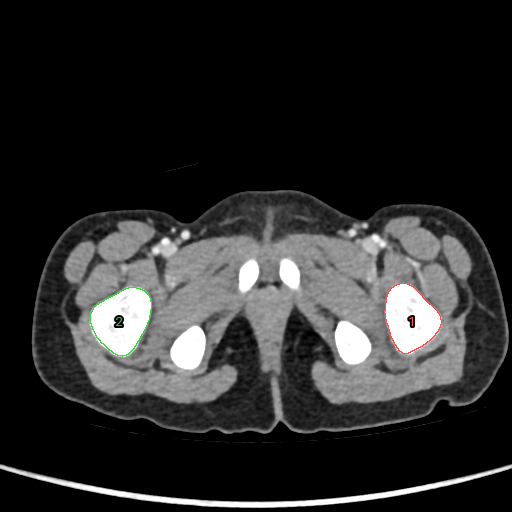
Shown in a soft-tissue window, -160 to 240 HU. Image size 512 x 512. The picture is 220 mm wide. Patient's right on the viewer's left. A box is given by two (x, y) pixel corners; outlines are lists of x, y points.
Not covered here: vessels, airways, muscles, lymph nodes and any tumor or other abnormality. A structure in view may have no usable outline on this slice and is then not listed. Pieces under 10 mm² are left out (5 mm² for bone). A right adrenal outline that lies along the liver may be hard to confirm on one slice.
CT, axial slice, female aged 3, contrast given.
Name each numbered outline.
1: upper left femur
2: upper right femur
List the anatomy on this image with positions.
Upper right femur: outline (128, 287) (144, 290) (150, 297) (151, 309) (147, 325) (136, 345) (128, 354) (122, 356) (113, 353) (96, 337) (90, 323) (90, 313) (96, 304)
Upper left femur: outline (399, 283) (407, 283) (413, 286) (437, 310) (441, 319) (440, 327) (435, 335) (422, 346) (408, 353) (402, 353) (394, 344) (384, 313) (387, 293) (391, 287)
Remaining bones: (171, 327)-(205, 369); (240, 261)-(257, 289); (280, 260)-(299, 287); (336, 322)-(370, 363)
Body surface (skin): outline (252, 190) (303, 192) (349, 216) (368, 214) (398, 204) (427, 204) (445, 208) (464, 218) (483, 241) (510, 310) (510, 355) (489, 386) (469, 403) (445, 407) (393, 425) (333, 433) (280, 430) (232, 434) (186, 433) (142, 421) (110, 417) (63, 397) (44, 382) (32, 355) (34, 302) (48, 255) (67, 228) (81, 218) (110, 210) (155, 210) (191, 221) (217, 202)